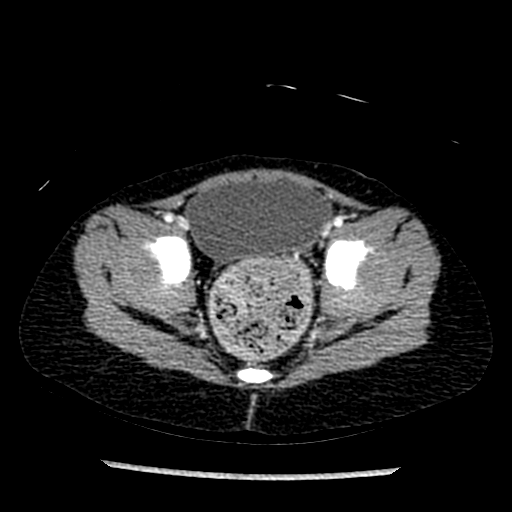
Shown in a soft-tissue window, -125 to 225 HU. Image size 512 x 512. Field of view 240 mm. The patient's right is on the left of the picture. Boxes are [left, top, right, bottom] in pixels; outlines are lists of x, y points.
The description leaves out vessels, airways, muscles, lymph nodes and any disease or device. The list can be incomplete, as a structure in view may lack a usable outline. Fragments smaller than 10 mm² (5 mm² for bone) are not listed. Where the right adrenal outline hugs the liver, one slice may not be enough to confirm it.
Pediatric CT, axial slice, 4-year-old male, with intravenous and oral contrast.
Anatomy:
Urinary bladder: outline 254,181 283,181 310,188 326,197 333,211 317,230 313,241 305,247 228,259 206,254 194,239 185,205 201,192
Rectum: outline 278,254 296,256 309,269 312,283 309,319 295,340 274,357 253,361 232,355 218,340 210,320 208,303 212,283 222,269 238,260
Bones: [146, 236, 189, 284]; [238, 368, 271, 382]; [325, 240, 371, 289]
Skin surface: outline 234,154 290,157 346,166 378,180 409,201 453,247 475,280 485,303 492,344 487,362 475,383 453,399 396,419 308,435 270,437 193,431 122,415 82,397 34,369 20,345 21,311 40,269 74,221 107,196 130,184 169,170